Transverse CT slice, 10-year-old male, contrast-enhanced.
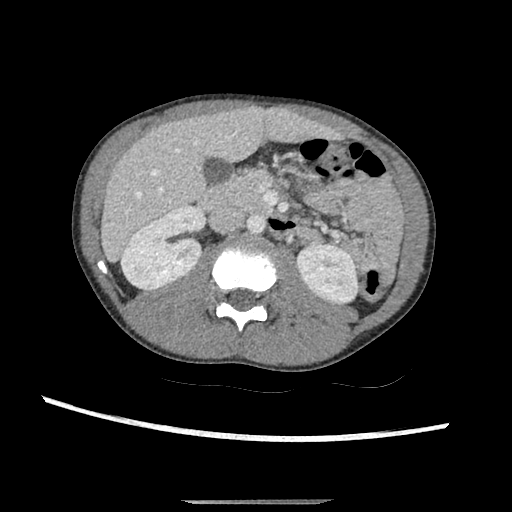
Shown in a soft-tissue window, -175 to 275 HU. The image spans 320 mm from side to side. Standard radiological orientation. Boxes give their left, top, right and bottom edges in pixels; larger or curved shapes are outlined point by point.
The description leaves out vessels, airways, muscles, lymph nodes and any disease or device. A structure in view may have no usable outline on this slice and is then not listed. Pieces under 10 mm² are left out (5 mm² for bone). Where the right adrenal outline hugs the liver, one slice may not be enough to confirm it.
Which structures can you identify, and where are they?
Liver: outline (250, 105) (264, 109) (272, 106) (287, 108) (336, 130) (344, 137) (334, 139) (316, 135) (292, 142) (266, 139) (238, 161) (221, 154) (205, 156) (200, 163) (204, 189) (198, 198) (140, 225) (125, 241) (117, 260) (109, 261) (101, 244) (101, 218) (108, 178) (124, 152) (163, 123). Right kidney: outline (187, 205) (201, 210) (205, 216) (204, 225) (195, 231) (173, 235) (162, 241) (171, 243) (184, 237) (194, 237) (200, 246) (200, 256) (195, 266) (186, 274) (156, 289) (140, 289) (131, 284) (120, 264) (129, 239) (152, 220). Duodenum: outline (236, 175) (238, 177) (237, 185) (242, 190) (253, 194) (262, 194) (261, 199) (266, 204) (277, 212) (287, 214) (297, 221) (298, 229) (291, 237) (286, 239) (274, 238) (269, 233) (267, 221) (262, 215) (251, 214) (244, 209) (234, 206) (219, 207) (207, 214) (196, 204) (209, 186) (227, 184). Gallbladder: left=202, top=156, right=234, bottom=185. Vertebral canal at left=229, top=288, right=254, bottom=310. Pancreas: left=239, top=170, right=271, bottom=192. Small bowel: outline (388, 175) (397, 189) (404, 211) (395, 277) (388, 287) (384, 285) (382, 272) (376, 267) (369, 267) (358, 276) (350, 253) (335, 244) (310, 243) (296, 250) (286, 246) (284, 242) (297, 234) (301, 223) (319, 230) (330, 239) (350, 240) (364, 236) (352, 230) (343, 217) (326, 215) (296, 199) (290, 192) (292, 177) (326, 186) (339, 180) (368, 181). Large bowel at outline (313, 137) (363, 142) (378, 155) (388, 171) (383, 176) (370, 179) (345, 178) (322, 184) (319, 178) (304, 166) (296, 150) (296, 146) (301, 141); left=360, top=268, right=384, bottom=302. Left kidney at outline (314, 244) (336, 246) (350, 256) (355, 267) (358, 285) (357, 295) (351, 302) (335, 303) (327, 301) (312, 292) (305, 284) (298, 269) (296, 258) (304, 247). Bone at left=98, top=261, right=106, bottom=272; left=212, top=249, right=276, bottom=291; outline (222, 303) (229, 304) (238, 311) (247, 311) (255, 306) (260, 305) (265, 310) (267, 316) (263, 321) (249, 319) (240, 330) (233, 318) (230, 316) (219, 317) (216, 314) (216, 308). Body surface (skin) at outline (222, 93) (297, 98) (343, 110) (389, 139) (415, 166) (429, 192) (435, 218) (435, 243) (429, 275) (420, 295) (407, 312) (383, 333) (330, 365) (308, 371) (277, 371) (241, 363) (192, 363) (160, 355) (131, 337) (112, 318) (78, 261) (72, 237) (74, 193) (80, 172) (96, 145) (117, 125) (145, 110) (189, 96).